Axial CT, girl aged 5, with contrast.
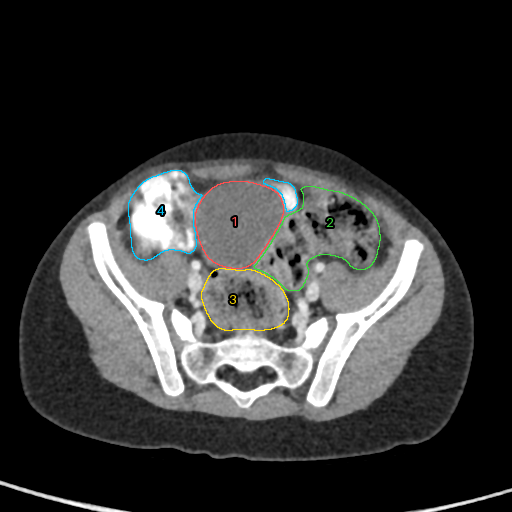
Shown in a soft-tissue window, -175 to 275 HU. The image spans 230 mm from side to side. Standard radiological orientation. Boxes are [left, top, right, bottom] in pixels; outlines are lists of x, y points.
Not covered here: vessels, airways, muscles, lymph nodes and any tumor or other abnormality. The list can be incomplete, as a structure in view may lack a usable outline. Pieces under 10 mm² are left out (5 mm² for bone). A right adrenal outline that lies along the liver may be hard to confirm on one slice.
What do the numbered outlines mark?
1: bladder
2: large bowel
3: rectum
4: small bowel
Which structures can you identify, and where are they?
| Label | Position |
|---|---|
| Small bowel | outline 170,170 184,172 193,189 202,195 193,210 196,246 190,253 169,249 151,259 139,259 131,247 128,202 143,181; outline 265,178 288,182 294,187 297,197 297,204 292,210 286,211 282,195 275,188 263,183 263,180; area 11.4 cm² |
| Large bowel | outline 304,186 339,191 360,201 375,216 380,240 376,257 369,267 356,269 341,257 320,254 307,262 308,274 303,286 299,290 287,290 253,266 284,217 302,207 300,189; area 15.4 cm² |
| Bladder | outline 229,181 248,181 271,188 278,193 283,204 281,220 268,243 253,263 242,268 225,267 209,259 202,249 195,226 195,212 204,195 217,184; area 12.1 cm² |
| Rectum | outline 218,268 251,269 272,279 283,290 288,301 288,316 284,323 264,330 224,330 217,327 206,313 201,291 210,273; area 9.2 cm² |
| Bone | outline 93,222 100,222 105,226 114,261 129,284 140,295 164,306 162,317 174,350 176,369 183,384 183,390 175,396 164,391 152,355 136,321 102,279 96,267 87,229; outline 174,309 191,321 191,332 202,344 213,345 249,335 291,349 302,345 306,339 304,332 321,318 326,319 328,328 320,343 307,350 312,359 311,369 300,384 294,387 276,385 247,407 242,407 215,382 200,383 188,374 181,354 189,342 182,340 176,333 171,321 with a hole 225,363 241,372 267,365 276,371 278,377 271,383 241,391 216,378 215,370; outline 410,239 417,240 423,248 409,287 356,342 339,373 328,401 322,406 315,406 308,401 307,396 320,358 337,326 337,314 364,308 384,290 396,271 405,242 |
| Body surface (skin) | outline 231,131 279,132 351,154 405,195 447,243 461,269 471,299 473,354 467,382 453,415 430,438 379,453 340,459 226,459 105,443 53,424 29,403 18,367 20,315 32,275 53,239 88,200 147,158 193,138 |